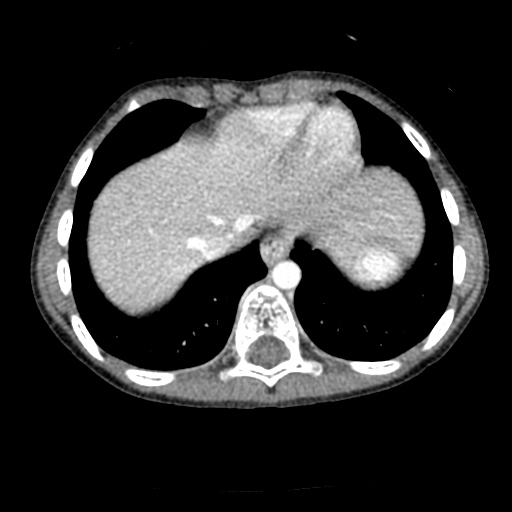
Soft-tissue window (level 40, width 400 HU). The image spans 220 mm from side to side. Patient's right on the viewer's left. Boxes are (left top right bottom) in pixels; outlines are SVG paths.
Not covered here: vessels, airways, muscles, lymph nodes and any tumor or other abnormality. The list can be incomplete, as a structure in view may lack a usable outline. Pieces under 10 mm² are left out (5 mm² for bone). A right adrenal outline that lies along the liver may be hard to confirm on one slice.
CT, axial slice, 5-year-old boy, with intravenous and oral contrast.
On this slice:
Right lung: outline M162 100L179 102L201 114L175 139L114 172L92 199L83 239L85 260L95 288L104 301L121 315L135 321L154 322L165 317L195 274L213 264L253 246L265 267V273L249 283L239 296L229 333L221 348L203 361L166 367L134 363L98 343L78 307L70 265L78 192L96 152L129 114Z
Liver: outline M230 115L244 117L260 136L307 144L330 156L354 160L367 168L386 169L400 176L415 194L422 214L423 234L416 255H410L397 239L388 236L357 239L334 255L304 231L271 227L242 245L198 265L169 298L147 311L132 313L112 301L96 279L88 247L90 219L101 190L115 175L175 146L188 134L210 136Z
Heart: outline M304 102H312L326 108L336 107L346 114L351 122L354 135L353 148L348 156L335 155L308 141L263 134L245 112L246 109L278 108Z
Spinal canal: (251 337 285 367)
Esophagus: (261 235 289 259)
Left lung: outline M344 95L366 102L402 131L427 166L450 230V287L441 314L419 340L382 359L351 358L326 350L306 331L295 304L296 291L304 274L292 256L295 250L320 255L339 278L359 294L383 298L395 294L412 277L426 243L428 221L419 192L399 169L365 157L358 121Z
Stomach: (342 240 406 286)
Bones: (57 210 72 245); (57 259 70 293); (71 149 92 185); (72 316 102 359); (126 369 173 386); (129 101 138 109); outline M259 286L276 289L281 294L297 329L299 355L305 362L319 364L321 366L319 374L291 371L272 385L253 376H233L227 380L221 377L222 371L233 369L240 361L235 346L243 298Z with a hole M264 333L282 339L291 354L287 361L271 369L249 363L244 355L248 345Z; (351 361 399 374); (404 124 429 157); (424 309 453 349); (442 190 458 224); (453 246 466 283)
Skin surface: outline M292 70L335 72L362 82L403 111L433 141L464 184L486 241L487 284L475 313L449 349L424 370L388 389L350 399L293 407L204 408L159 403L118 389L92 371L60 341L43 318L32 290L34 239L64 169L109 109L124 94L141 84L184 76L247 80Z